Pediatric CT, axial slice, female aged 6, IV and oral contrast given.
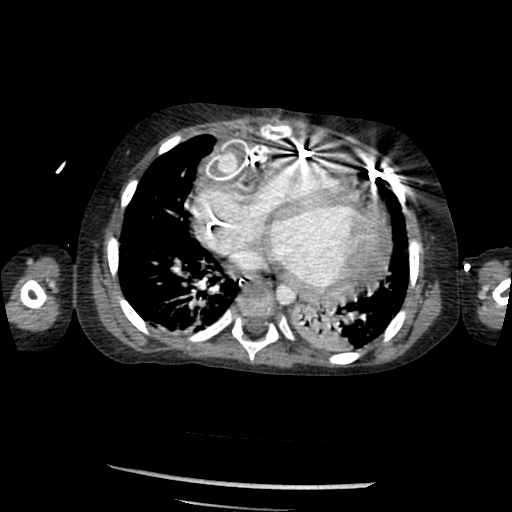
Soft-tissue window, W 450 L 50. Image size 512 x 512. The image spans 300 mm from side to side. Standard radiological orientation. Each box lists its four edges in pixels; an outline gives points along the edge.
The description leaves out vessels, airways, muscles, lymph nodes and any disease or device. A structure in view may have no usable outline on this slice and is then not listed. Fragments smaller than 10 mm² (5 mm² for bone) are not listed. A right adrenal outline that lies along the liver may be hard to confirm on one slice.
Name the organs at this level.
Right lung, heart, esophagus, spinal canal and left lung.
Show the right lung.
Outline (202, 134) (212, 136) (215, 143) (199, 163) (187, 204) (191, 230) (219, 268) (216, 273) (236, 284) (237, 294) (212, 323) (196, 321) (182, 329) (172, 330) (143, 319) (121, 290) (118, 279) (121, 226) (124, 212) (149, 164) (178, 144) with a hole (203, 277) (218, 288) (214, 291) (201, 288) (198, 283).
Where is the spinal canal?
At left=244, top=315, right=266, bottom=334.
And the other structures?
Heart: outline (290, 160) (332, 166) (361, 176) (373, 184) (392, 233) (389, 263) (377, 279) (349, 293) (316, 294) (263, 273) (241, 269) (198, 242) (191, 220) (193, 201) (198, 193) (241, 174)
Esophagus: left=233, top=273, right=254, bottom=288
Left lung: outline (378, 182) (396, 197) (405, 220) (408, 284) (401, 307) (383, 331) (371, 341) (355, 346) (342, 331) (355, 317) (347, 306) (360, 296) (371, 294) (380, 285) (388, 274) (392, 252) (389, 216) (378, 192)
Bones: left=20, top=280, right=46, bottom=308; left=107, top=238, right=118, bottom=274; outline (120, 300) (126, 301) (141, 318) (145, 325) (147, 331) (146, 333) (138, 329) (128, 319) (122, 309); left=122, top=181, right=136, bottom=206; left=159, top=136, right=180, bottom=153; outline (228, 310) (231, 314) (231, 320) (219, 331) (208, 338) (200, 341) (193, 341) (190, 339) (195, 334) (205, 330) (220, 320); outline (237, 318) (241, 320) (241, 338) (245, 341) (263, 341) (266, 338) (270, 324) (274, 326) (278, 336) (274, 341) (266, 344) (256, 351) (253, 355) (253, 358) (251, 359) (248, 351) (232, 333); left=262, top=124, right=291, bottom=140; left=280, top=317, right=293, bottom=339; left=330, top=352, right=358, bottom=364; outline (386, 161) (390, 163) (389, 164) (395, 176) (403, 186) (403, 194) (405, 198) (403, 204) (394, 192) (392, 184) (384, 175) (382, 164); outline (400, 312) (404, 313) (403, 322) (400, 328) (394, 335) (387, 341) (385, 341) (384, 338) (386, 329) (392, 320); left=409, top=241, right=419, bottom=285; left=492, top=279, right=510, bottom=305
Skin surface: outline (190, 102) (252, 109) (281, 108) (361, 118) (386, 124) (408, 136) (425, 155) (439, 181) (461, 252) (478, 254) (504, 246) (511, 249) (510, 302) (497, 334) (489, 341) (482, 341) (458, 326) (420, 357) (392, 369) (361, 375) (270, 375) (191, 363) (125, 363) (104, 354) (74, 326) (44, 349) (31, 351) (21, 347) (14, 337) (1, 300) (1, 268) (20, 251) (35, 244) (53, 244) (65, 249) (72, 246) (78, 237) (90, 197) (122, 139) (151, 114)